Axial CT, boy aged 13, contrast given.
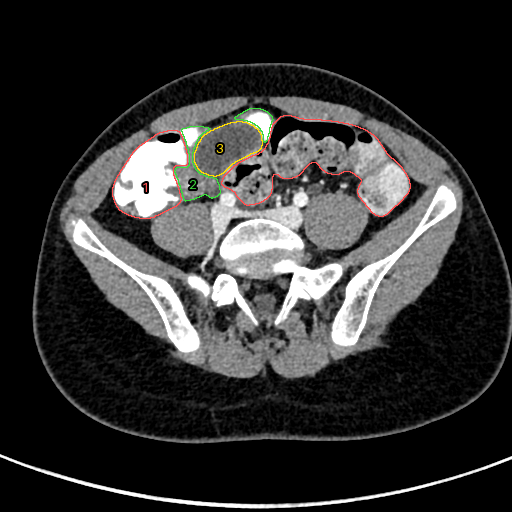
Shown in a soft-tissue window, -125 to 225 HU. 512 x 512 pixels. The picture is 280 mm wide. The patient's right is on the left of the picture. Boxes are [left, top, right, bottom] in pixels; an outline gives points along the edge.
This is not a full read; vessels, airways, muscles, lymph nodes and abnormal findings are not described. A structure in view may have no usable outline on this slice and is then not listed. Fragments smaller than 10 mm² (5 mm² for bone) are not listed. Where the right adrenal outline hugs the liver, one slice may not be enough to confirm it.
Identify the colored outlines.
1: large intestine
2: small intestine
3: urinary bladder
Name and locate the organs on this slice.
[{"structure": "large intestine", "location": ["outline 167,130 180,132 187,153 187,164 176,165 173,168 180,202 150,218 134,217 122,212 112,196 112,187 117,175 139,145 155,134", "outline 283,115 338,121 367,130 406,173 410,183 408,193 387,214 378,216 358,196 361,180 357,176 349,171 327,173 312,162 292,178 274,174 270,195 259,203 244,204 233,191 221,184 222,178 238,162 265,147 272,124"]},
{"structure": "small intestine", "location": ["outline 189,126 203,126 210,128 198,138 193,149 192,161 195,168 201,174 217,179 220,193 215,197 211,198 204,194 190,200 185,201 183,199 174,170 176,167 186,167 189,164 188,149 181,131 182,128", "outline 249,108 263,109 272,116 273,119 269,128 267,140 265,142 263,141 262,132 256,125 246,120 234,118 238,114"]},
{"structure": "urinary bladder", "location": ["outline 236,121 247,122 258,129 262,140 261,148 236,161 219,175 213,176 201,172 194,162 194,152 201,137 214,128"]},
{"structure": "bones", "location": ["outline 79,220 119,260 141,273 162,279 170,286 177,296 187,320 197,334 199,341 197,348 187,352 181,351 168,336 162,317 145,290 118,265 74,241 75,226 72,222 77,223", "[188, 276, 209, 295]", "outline 220,274 227,274 235,280 237,290 249,308 256,323 243,310 235,298 230,303 221,305 218,305 217,301 212,299 211,296 213,292 213,285 216,278", "outline 260,218 272,220 285,226 301,240 303,246 301,248 294,247 290,250 273,247 262,251 243,253 234,259 224,258 220,254 220,247 229,233 243,222", "outline 282,260 290,260 297,266 305,267 310,270 320,269 330,264 338,264 341,266 341,274 318,298 316,299 310,296 307,299 299,296 287,312 286,316 276,323 275,321 282,310 294,274 292,271 274,271 274,265", "outline 440,186 445,186 451,191 455,199 455,208 423,231 383,275 371,299 364,326 357,340 350,345 336,343 332,339 333,324 346,298 347,285 366,266 392,254 412,235"]},
{"structure": "skin surface", "location": ["outline 246,62 291,62 350,78 400,108 432,134 465,169 510,260 511,343 510,356 493,382 460,411 416,429 371,439 292,441 264,438 186,445 137,437 107,427 72,405 48,376 32,331 32,290 44,227 64,177 115,118 153,90 197,70"]}]